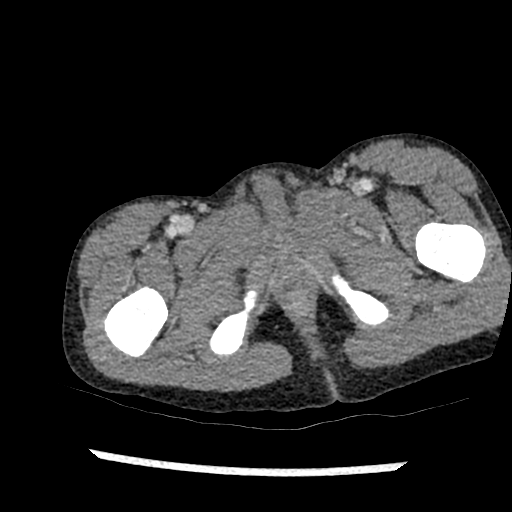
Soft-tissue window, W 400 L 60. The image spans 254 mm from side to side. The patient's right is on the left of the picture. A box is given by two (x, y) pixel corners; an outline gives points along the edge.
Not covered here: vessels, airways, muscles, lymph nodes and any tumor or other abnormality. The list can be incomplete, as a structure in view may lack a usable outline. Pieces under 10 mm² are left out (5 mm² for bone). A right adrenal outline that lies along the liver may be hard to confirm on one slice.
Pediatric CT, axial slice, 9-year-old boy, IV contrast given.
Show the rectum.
At (286, 289)-(310, 318); area 1.5 cm².
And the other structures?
- Upper right femur: outline (144, 287) (153, 288) (161, 296) (168, 314) (161, 328) (143, 353) (133, 356) (123, 352) (112, 342) (105, 328) (105, 319) (113, 305); area 7.4 cm²
- Upper left femur: outline (431, 222) (466, 224) (478, 231) (483, 241) (483, 258) (477, 274) (471, 280) (457, 279) (427, 267) (419, 261) (415, 249) (416, 235) (421, 227); area 7.9 cm²
- Remaining bones: outline (250, 291) (255, 292) (254, 304) (247, 312) (246, 325) (241, 344) (235, 351) (230, 354) (218, 354) (214, 352) (210, 346) (210, 340) (213, 333) (225, 318) (239, 313) (246, 308) (244, 299); outline (334, 276) (338, 276) (346, 282) (352, 290) (368, 294) (382, 303) (387, 309) (387, 317) (383, 321) (376, 324) (369, 324) (362, 321) (356, 315) (352, 307) (334, 284)
- Body surface (skin): outline (388, 134) (420, 134) (457, 149) (480, 171) (510, 219) (510, 302) (495, 343) (486, 356) (366, 401) (297, 411) (191, 411) (108, 393) (87, 384) (74, 372) (66, 357) (62, 338) (64, 292) (76, 245) (96, 218) (120, 204) (145, 196) (206, 194) (239, 173) (262, 164) (321, 164) (358, 142)